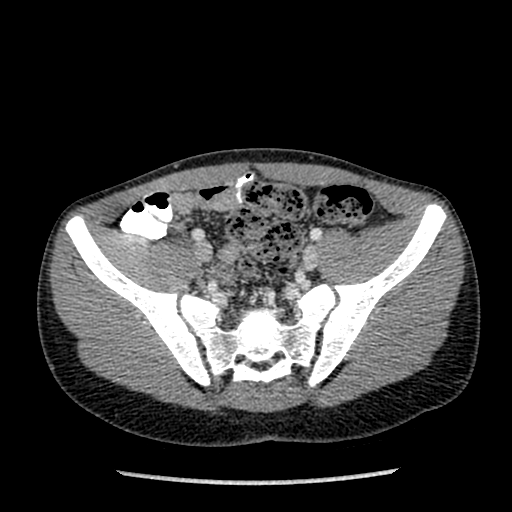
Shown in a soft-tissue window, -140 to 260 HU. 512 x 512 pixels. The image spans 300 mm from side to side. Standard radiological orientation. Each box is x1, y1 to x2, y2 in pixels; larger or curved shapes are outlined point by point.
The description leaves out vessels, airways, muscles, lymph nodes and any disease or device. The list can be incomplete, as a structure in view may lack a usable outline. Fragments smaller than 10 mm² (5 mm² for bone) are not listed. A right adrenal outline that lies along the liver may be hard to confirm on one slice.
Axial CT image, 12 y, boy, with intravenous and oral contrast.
Anatomy:
- Large intestine: x1=120 y1=199 x2=166 y2=239; outline [251, 181, 298, 186, 307, 194, 311, 206, 322, 186, 354, 184, 367, 188, 373, 194, 376, 206, 367, 219, 355, 225, 311, 223, 306, 229, 299, 261, 283, 283, 224, 290, 212, 277, 210, 267, 215, 263, 233, 262, 240, 256, 228, 239, 224, 224, 230, 211, 242, 208, 245, 189]
- Small intestine: outline [248, 170, 253, 171, 255, 176, 244, 184, 241, 203, 237, 208, 215, 211, 192, 207, 184, 213, 165, 221, 152, 214, 144, 201, 144, 196, 150, 192, 227, 182, 234, 180]; x1=172 y1=220 x2=186 y2=233; x1=217 y1=244 x2=237 y2=261
- Skeleton: outline [432, 204, 442, 209, 445, 218, 427, 252, 403, 279, 380, 297, 341, 360, 314, 385, 309, 380, 322, 349, 327, 316, 315, 333, 309, 363, 294, 362, 288, 373, 268, 381, 236, 380, 231, 367, 215, 374, 202, 339, 189, 324, 187, 328, 195, 337, 209, 379, 207, 384, 201, 384, 182, 368, 141, 310, 96, 276, 66, 230, 72, 218, 80, 217, 100, 251, 118, 271, 143, 288, 175, 294, 179, 313, 179, 302, 187, 294, 215, 305, 218, 310, 215, 325, 223, 333, 229, 333, 248, 314, 263, 310, 271, 312, 281, 325, 295, 326, 302, 315, 298, 300, 322, 284, 334, 292, 337, 303, 340, 297, 335, 290, 337, 286, 366, 282, 397, 259, 418, 228, 426, 208] with a hole [278, 350, 286, 355, 285, 358, 263, 372, 233, 362, 239, 353, 258, 361]
- Outer skin contour: outline [235, 148, 289, 148, 327, 154, 388, 176, 428, 186, 450, 202, 471, 247, 480, 295, 477, 357, 469, 381, 456, 398, 394, 429, 362, 439, 335, 443, 266, 442, 234, 447, 193, 447, 154, 441, 117, 429, 88, 413, 62, 390, 46, 363, 36, 316, 40, 264, 58, 217, 70, 204, 84, 196, 165, 164, 197, 154]